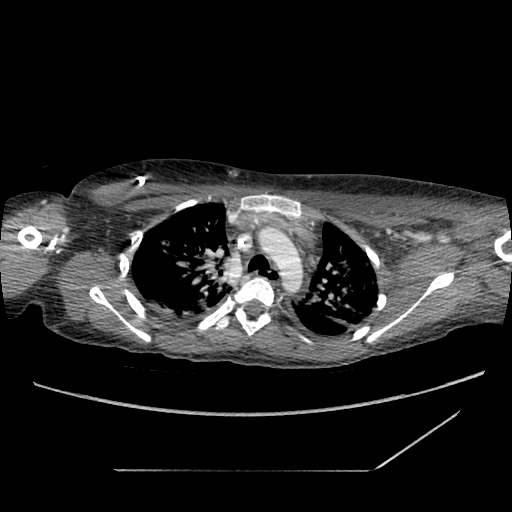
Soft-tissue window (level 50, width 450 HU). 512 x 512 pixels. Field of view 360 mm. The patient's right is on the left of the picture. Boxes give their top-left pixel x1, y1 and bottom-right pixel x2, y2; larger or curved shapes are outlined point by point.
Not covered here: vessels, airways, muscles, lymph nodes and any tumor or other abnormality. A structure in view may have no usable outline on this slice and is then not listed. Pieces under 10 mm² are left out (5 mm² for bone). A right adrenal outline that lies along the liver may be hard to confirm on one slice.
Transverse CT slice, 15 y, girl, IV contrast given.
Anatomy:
- Spinal canal: x1=246 y1=301 x2=261 y2=315
- Right lung: outline [209, 202, 219, 203, 225, 209, 227, 250, 221, 247, 207, 249, 202, 267, 211, 280, 227, 291, 214, 305, 200, 312, 176, 313, 142, 296, 132, 278, 132, 260, 149, 230, 186, 208]; 37.7 cm²
- Left lung: outline [326, 223, 343, 232, 365, 253, 375, 274, 377, 286, 377, 298, 370, 312, 356, 323, 347, 323, 344, 331, 334, 335, 312, 331, 301, 322, 295, 309, 295, 306, 306, 299, 310, 303, 322, 301, 327, 305, 334, 299, 334, 294, 324, 286, 326, 279, 312, 283, 322, 254, 322, 229]; 26.3 cm²
- Thymus: outline [256, 213, 272, 214, 287, 220, 304, 228, 310, 237, 308, 239, 304, 239, 291, 229, 273, 222, 263, 222, 251, 227, 240, 227, 237, 225, 237, 221, 241, 216]; 3.6 cm²
- Esophagus: x1=256 y1=267 x2=280 y2=284; 1.5 cm²
- Bones: x1=17 y1=226 x2=42 y2=248; outline [95, 286, 99, 288, 108, 303, 125, 321, 150, 337, 149, 341, 146, 341, 141, 338, 132, 331, 112, 310, 107, 306, 98, 303, 90, 296, 89, 292]; x1=119 y1=254 x2=128 y2=277; outline [125, 290, 130, 292, 143, 307, 144, 316, 142, 318, 138, 316, 138, 314, 129, 304, 124, 292]; x1=130 y1=231 x2=142 y2=250; x1=176 y1=200 x2=196 y2=209; outline [228, 297, 234, 303, 231, 309, 222, 316, 227, 319, 227, 324, 224, 327, 217, 329, 216, 328, 218, 323, 216, 322, 205, 329, 200, 329, 200, 323, 206, 317, 218, 309, 227, 300]; x1=234 y1=278 x2=273 y2=306; outline [238, 308, 242, 309, 245, 314, 246, 320, 249, 322, 256, 322, 259, 317, 263, 314, 267, 314, 270, 320, 249, 335, 236, 316, 235, 313]; x1=240 y1=195 x2=301 y2=216; x1=353 y1=326 x2=369 y2=339; x1=366 y1=247 x2=379 y2=266; outline [418, 301, 418, 303, 398, 322, 382, 332, 372, 341, 369, 342, 367, 340, 370, 335, 396, 320]; x1=377 y1=294 x2=386 y2=309; outline [451, 272, 453, 274, 453, 278, 448, 285, 434, 289, 421, 299, 430, 284, 439, 275]; x1=494 y1=231 x2=511 y2=261
- Skin surface: outline [154, 158, 201, 160, 272, 174, 392, 176, 495, 196, 507, 208, 511, 229, 510, 296, 503, 315, 492, 323, 463, 327, 432, 341, 350, 365, 325, 369, 274, 369, 231, 361, 188, 361, 156, 353, 135, 353, 116, 347, 78, 343, 50, 329, 35, 308, 11, 313, 1, 296, 0, 281, 1, 216, 8, 202, 27, 192, 65, 193, 84, 178, 106, 168]